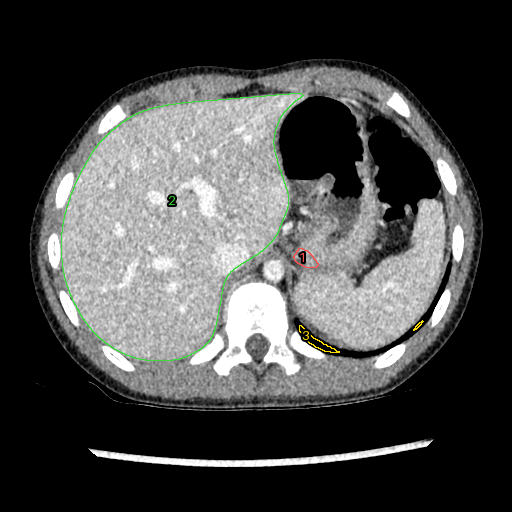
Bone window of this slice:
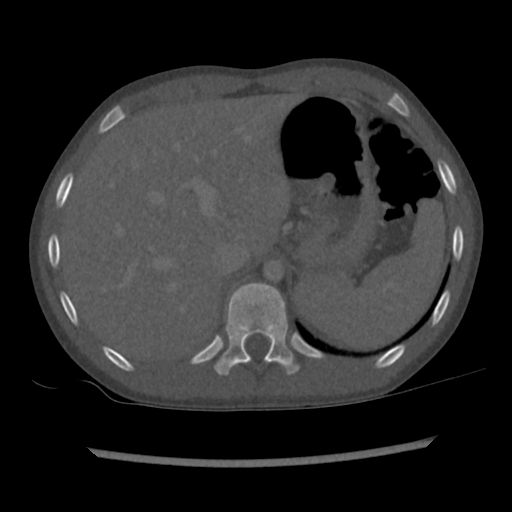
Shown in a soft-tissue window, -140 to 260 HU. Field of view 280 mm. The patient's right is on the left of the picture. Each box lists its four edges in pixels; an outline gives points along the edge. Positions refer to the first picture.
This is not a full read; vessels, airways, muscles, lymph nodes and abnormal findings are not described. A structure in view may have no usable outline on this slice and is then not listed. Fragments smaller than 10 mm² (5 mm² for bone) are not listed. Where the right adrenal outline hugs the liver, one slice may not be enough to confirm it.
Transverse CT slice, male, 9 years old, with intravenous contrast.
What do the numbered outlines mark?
1: pancreas
2: liver
3: left lung
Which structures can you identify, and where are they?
The liver is at outline (289, 93) (303, 95) (283, 113) (273, 140) (288, 193) (287, 210) (273, 240) (227, 276) (210, 340) (194, 353) (173, 360) (139, 359) (105, 343) (76, 308) (66, 285) (61, 259) (61, 232) (66, 207) (74, 184) (94, 148) (121, 122) (149, 108). Spinal canal: outline (255, 333) (265, 335) (270, 341) (266, 353) (261, 358) (253, 357) (245, 349) (246, 339) (250, 335). The stomach is at outline (312, 94) (334, 96) (346, 102) (356, 112) (363, 129) (374, 223) (361, 260) (347, 269) (323, 265) (308, 248) (300, 245) (312, 218) (312, 206) (290, 195) (276, 150) (275, 138) (281, 119) (296, 102). Spleen: outline (425, 200) (438, 200) (443, 206) (444, 240) (435, 291) (421, 316) (399, 336) (372, 349) (348, 347) (311, 326) (293, 302) (293, 289) (299, 279) (311, 270) (327, 269) (343, 274) (357, 287) (386, 259) (408, 250) (420, 206). Pancreas at outline (298, 248) (307, 250) (316, 260) (318, 265) (316, 267) (305, 267) (297, 263) (294, 260) (293, 256). Left lung: outline (299, 325) (301, 325) (314, 338) (334, 348) (339, 352) (324, 351) (309, 343) (299, 331); left=413, top=320, right=423, bottom=330. Large intestine at outline (369, 115) (386, 116) (417, 139) (429, 154) (441, 181) (439, 194) (423, 197) (414, 216) (391, 224) (382, 222) (378, 215) (366, 140) (366, 118). Bones: outline (54, 233) (57, 235) (60, 243) (60, 260) (57, 267) (55, 268) (50, 263) (47, 254) (47, 242) (50, 236); outline (70, 172) (73, 175) (74, 179) (70, 193) (63, 206) (57, 207) (55, 201) (55, 194) (57, 188) (62, 178); outline (61, 291) (65, 292) (69, 296) (76, 309) (78, 317) (77, 325) (75, 325) (70, 320) (64, 311) (60, 301); outline (117, 105) (125, 114) (125, 117) (107, 131) (99, 133) (98, 129) (100, 122) (106, 114); outline (102, 346) (108, 346) (120, 353) (134, 368) (130, 371) (127, 371) (118, 367) (106, 357) (103, 352); outline (216, 334) (219, 335) (223, 341) (222, 348) (207, 361) (198, 364) (190, 363) (192, 357) (209, 344); outline (251, 282) (273, 286) (285, 302) (285, 344) (293, 355) (293, 361) (299, 366) (292, 374) (287, 374) (279, 363) (264, 360) (270, 341) (260, 332) (251, 334) (245, 340) (244, 347) (251, 358) (250, 361) (232, 366) (227, 375) (220, 375) (214, 369) (214, 365) (229, 345) (225, 330) (229, 296) (240, 286); outline (294, 332) (296, 332) (301, 339) (309, 346) (319, 351) (323, 355) (323, 357) (319, 359) (311, 358) (296, 350) (290, 344) (290, 338); outline (400, 344) (403, 344) (405, 346) (405, 349) (397, 360) (391, 365) (382, 368) (378, 368) (375, 366) (376, 359) (378, 357); left=387, top=92, right=409, bottom=117; outline (447, 289) (450, 293) (449, 303) (440, 320) (433, 326) (431, 318) (434, 309) (442, 294); outline (438, 159) (443, 160) (449, 166) (454, 175) (456, 181) (456, 189) (454, 194) (451, 194) (446, 189) (441, 179) (437, 165); outline (457, 225) (462, 229) (464, 239) (463, 249) (459, 260) (455, 259) (452, 252) (452, 234) (454, 228). The skin surface is at outline (318, 58) (362, 62) (399, 80) (445, 133) (471, 178) (481, 211) (481, 248) (469, 298) (453, 332) (440, 349) (397, 388) (380, 397) (354, 403) (298, 409) (173, 409) (137, 403) (109, 390) (81, 368) (61, 345) (40, 306) (32, 279) (29, 258) (32, 221) (44, 185) (63, 151) (102, 102) (122, 87) (142, 78) (194, 66) (266, 68).